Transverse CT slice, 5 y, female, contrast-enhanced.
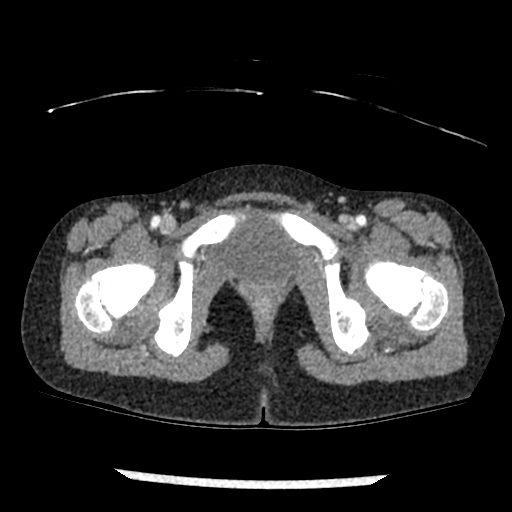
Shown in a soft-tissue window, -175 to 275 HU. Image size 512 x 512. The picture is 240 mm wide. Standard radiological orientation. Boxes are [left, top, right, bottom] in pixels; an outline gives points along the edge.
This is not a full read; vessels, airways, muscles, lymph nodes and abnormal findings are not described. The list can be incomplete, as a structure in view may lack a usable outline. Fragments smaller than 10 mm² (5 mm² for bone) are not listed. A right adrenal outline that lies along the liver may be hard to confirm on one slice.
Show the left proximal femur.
Outline 378,261 388,261 415,268 440,283 447,297 446,309 442,318 431,327 418,329 412,324 412,319 420,308 422,303 420,301 406,315 383,302 366,280 367,268.
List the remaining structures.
Right proximal femur: outline 128,264 142,264 151,267 155,273 152,285 130,309 119,317 114,316 102,303 101,308 109,318 111,327 104,332 92,331 82,321 76,308 76,298 80,288 90,280 94,273
Urinary bladder: outline 257,212 278,221 297,251 295,269 287,279 276,285 262,286 240,281 227,271 222,259 222,247 230,232 244,218
Uterus and cervix: [252, 287, 275, 305]
Rectum: [255, 307, 273, 336]
Other bones: [102, 305, 107, 311]; outline 181,261 190,264 193,270 191,331 190,339 186,347 177,356 174,356 161,349 154,339 154,336 159,328 159,311 175,297 180,286 182,273 180,269; outline 222,214 231,215 236,218 233,227 227,235 221,241 216,243 200,244 195,249 191,257 186,256 182,250 182,246 185,240 205,223; outline 286,213 294,214 303,218 324,233 333,242 337,249 334,255 329,259 325,259 321,250 316,245 305,245 295,240 287,232 280,221 281,216; outline 334,263 339,265 338,279 344,295 347,298 355,300 365,312 365,326 368,336 352,353 342,350 337,345 331,331 329,300 324,268 328,264
Skin surface: outline 250,164 296,168 354,189 429,194 449,204 468,222 483,245 495,275 501,299 501,322 487,362 463,398 394,419 345,427 224,429 143,418 61,392 40,378 24,351 22,306 38,253 60,219 89,200 158,192 215,170